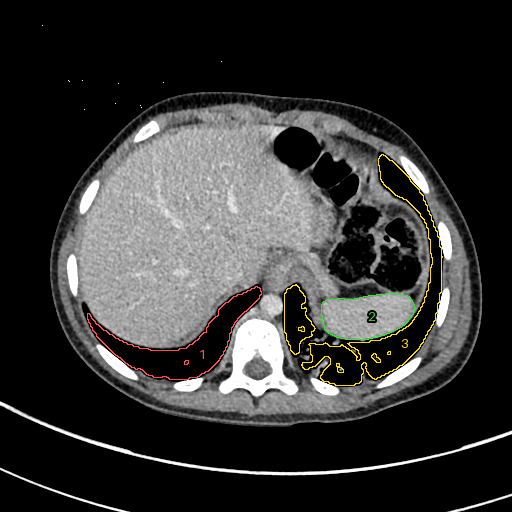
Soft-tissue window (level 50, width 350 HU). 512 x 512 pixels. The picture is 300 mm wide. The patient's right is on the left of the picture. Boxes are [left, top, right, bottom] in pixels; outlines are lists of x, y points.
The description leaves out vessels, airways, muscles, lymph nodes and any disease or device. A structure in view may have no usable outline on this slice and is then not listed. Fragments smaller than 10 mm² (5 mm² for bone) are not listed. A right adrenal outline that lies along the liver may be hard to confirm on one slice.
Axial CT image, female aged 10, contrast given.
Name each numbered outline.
1: right lung
2: spleen
3: left lung
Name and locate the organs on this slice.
Spinal canal at [245, 358, 269, 379]. Right lung at outline 255,286 260,288 261,294 234,323 227,346 219,360 208,371 188,379 153,377 139,368 131,367 96,336 87,319 89,313 104,330 128,344 151,350 177,350 185,348 205,332 208,323 218,314 218,309 225,302. The left lung is at [284, 284, 315, 354]; outline 381,154 392,160 423,195 441,247 441,292 433,324 419,348 402,365 374,379 366,371 364,362 359,383 335,385 320,378 330,363 327,356 315,366 302,367 302,362 312,360 308,344 342,344 358,360 358,351 347,343 379,340 407,326 420,309 430,281 432,258 428,229 420,214 381,181 378,165. The esophagus is at [263, 263, 288, 293]. Liver at outline 258,123 284,126 271,137 268,148 276,163 313,199 315,222 309,249 270,247 257,277 230,287 201,324 177,343 149,347 107,329 92,314 82,295 79,251 86,217 109,174 136,148 164,134 195,127 240,127. The spleen is at outline 385,293 407,295 414,304 413,314 401,327 368,339 340,338 324,329 321,315 323,301 337,298 353,299. Stomach at outline 306,252 314,253 318,257 325,272 338,290 338,294 336,296 323,297 318,290 314,276 311,271 304,265 295,265 289,267 285,263 276,260 287,253; [313, 200, 334, 247]. Large intestine at outline 292,125 309,126 335,140 365,170 381,206 389,211 401,210 414,221 421,235 424,254 423,277 414,290 409,293 385,291 372,284 347,287 332,276 325,257 338,226 340,211 324,194 277,161 270,148 272,139. Skeleton at [67, 255, 77, 294]; outline 95,181 98,182 96,194 88,208 82,213 80,211 80,203 82,197 89,186; outline 98,345 102,346 121,361 135,374 136,378 133,379 127,377 114,369 103,358 98,350; [134, 121, 159, 141]; [174, 378, 201, 391]; outline 252,319 265,320 276,329 283,353 282,374 296,386 297,390 294,393 288,394 277,387 269,387 259,395 254,395 244,387 235,387 226,393 220,390 220,385 231,376 233,371 232,353 238,328 with a hole 254,355 261,355 270,363 273,370 270,375 260,380 254,380 242,373 244,364; [311, 378, 338, 395]; outline 416,358 419,358 420,360 416,368 412,372 390,385 378,387 378,385 389,375; outline 402,157 411,162 423,176 427,184 427,192 423,191 407,173 401,162; outline 446,288 449,292 448,306 443,321 440,325 438,325 438,309 442,293; [438, 222, 451, 259]. Outer skin contour at outline 193,92 247,92 342,102 383,116 411,137 459,207 479,263 479,330 467,361 451,380 426,395 351,423 260,427 201,421 150,409 110,385 78,355 62,329 50,285 52,241 64,206 89,165 136,116 166,98.